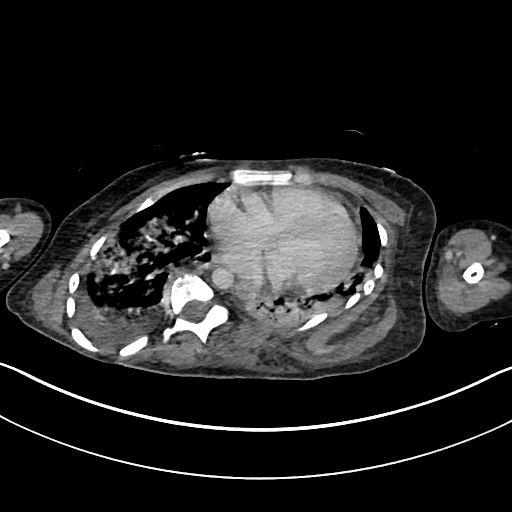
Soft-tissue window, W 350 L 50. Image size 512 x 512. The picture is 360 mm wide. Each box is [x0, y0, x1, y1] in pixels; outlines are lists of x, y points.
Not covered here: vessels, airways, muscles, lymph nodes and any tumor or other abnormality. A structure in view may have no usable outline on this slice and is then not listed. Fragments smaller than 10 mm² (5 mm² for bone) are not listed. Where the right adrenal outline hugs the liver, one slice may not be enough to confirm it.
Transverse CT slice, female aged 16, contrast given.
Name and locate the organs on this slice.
Vertebral canal: [182, 301, 207, 322]
Right lung: outline 158,276 163,276 164,279 159,286 160,296 154,303 143,305 138,300 137,303 123,306 120,304 119,301 115,299 127,286 130,286 132,284 144,284 145,288 139,295 139,297 146,298 158,288 154,284 155,278; outline 198,184 222,184 224,186 207,204 203,232 199,236 195,237 188,226 194,223 200,216 200,206 193,211 190,217 183,221 184,227 172,223 170,216 167,213 163,213 161,215 154,215 139,225 134,230 132,237 124,236 122,226 135,214 153,206 167,194 175,190; outline 181,244 196,246 199,248 199,250 192,255 188,253 186,255 182,255 177,260 174,260 170,256
Left lung: [360, 209, 379, 261]
Heart: outline 242,185 305,186 345,200 355,211 361,229 360,254 347,277 322,293 284,296 266,293 226,272 218,263 210,243 209,211 221,193
Esophagus: [235, 283, 255, 301]
Left breast: [381, 186, 391, 192]
Bone: [0, 230, 9, 246]; [67, 298, 74, 316]; [69, 274, 79, 292]; outline 73,329 79,330 96,350 93,351 80,345 72,336; [90, 237, 104, 256]; outline 142,337 146,338 146,342 143,347 131,354 122,355 120,353 120,351 123,348; [139, 199, 152, 210]; outline 215,305 224,308 226,310 227,317 223,322 214,326 208,332 205,341 202,341 195,332 189,329 177,330 171,333 165,339 165,330 173,328 176,324 177,319 179,318 190,323 198,324 205,319 209,311; outline 186,275 198,277 207,285 213,294 209,299 206,300 195,298 189,299 184,303 180,310 177,313 175,313 173,311 172,301 170,298 172,286 178,278 183,279; [234, 170, 290, 183]; [301, 313, 326, 329]; [346, 294, 359, 307]; [363, 280, 374, 294]; [374, 265, 382, 277]; [378, 224, 387, 245]; [463, 262, 483, 283]
Body surface (skin): outline 310,156 379,166 411,180 428,195 441,225 488,220 509,226 511,317 500,321 482,320 467,329 449,331 433,325 432,318 427,316 428,327 412,353 365,373 307,380 218,379 162,375 89,359 24,324 11,311 0,292 1,198 33,200 58,221 118,177 138,168 177,159 266,160